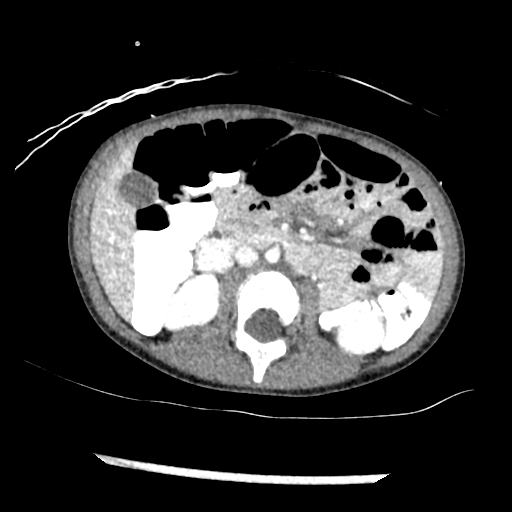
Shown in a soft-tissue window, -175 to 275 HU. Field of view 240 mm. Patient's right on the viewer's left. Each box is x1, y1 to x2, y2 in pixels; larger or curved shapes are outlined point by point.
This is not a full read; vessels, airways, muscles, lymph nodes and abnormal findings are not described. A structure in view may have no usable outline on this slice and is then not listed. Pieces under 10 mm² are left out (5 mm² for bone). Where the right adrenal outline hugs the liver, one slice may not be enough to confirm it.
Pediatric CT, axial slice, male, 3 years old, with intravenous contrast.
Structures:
Liver at outline [130, 144, 133, 145, 130, 164, 115, 183, 115, 191, 132, 210, 134, 277, 131, 313, 127, 320, 115, 308, 98, 277, 89, 234, 92, 206, 102, 177, 114, 158]. Gallbladder: x1=117 y1=171 x2=156 y2=206. The large intestine is at outline [236, 117, 273, 117, 291, 123, 294, 132, 302, 131, 312, 136, 319, 132, 343, 136, 399, 160, 403, 170, 389, 183, 373, 183, 347, 174, 320, 152, 311, 174, 282, 197, 261, 195, 241, 181, 214, 190, 214, 228, 197, 241, 191, 274, 162, 305, 159, 332, 153, 336, 143, 335, 130, 323, 136, 271, 133, 209, 154, 202, 157, 186, 151, 178, 131, 167, 135, 144, 145, 134, 163, 126]; outline [400, 281, 419, 292, 431, 303, 421, 325, 411, 338, 397, 349, 381, 350, 386, 337, 386, 318, 381, 312, 372, 308, 359, 307, 353, 310, 339, 322, 331, 334, 324, 333, 320, 328, 318, 323, 320, 313, 356, 300, 374, 298]. Right kidney at x1=161 y1=272 x2=218 y2=331. Duodenum at outline [263, 226, 272, 226, 285, 232, 292, 232, 297, 236, 298, 242, 291, 248, 284, 248, 275, 242, 263, 251, 258, 251, 249, 244, 242, 245, 235, 252, 232, 268, 223, 275, 218, 275, 208, 270, 198, 271, 195, 268, 196, 249, 200, 240, 206, 234, 218, 231, 229, 236, 245, 237, 253, 234]. Small intestine: outline [322, 156, 348, 176, 370, 184, 391, 184, 406, 169, 412, 174, 431, 204, 443, 243, 443, 270, 432, 299, 399, 279, 373, 297, 352, 299, 317, 312, 320, 280, 312, 274, 295, 273, 283, 256, 285, 250, 294, 248, 304, 238, 308, 229, 304, 225, 296, 229, 285, 220, 278, 225, 258, 225, 232, 217, 216, 228, 216, 190, 243, 184, 264, 198, 285, 198, 312, 175]. Pancreas at x1=220 y1=219 x2=257 y2=235. Spinal canal: x1=246 y1=309 x2=283 y2=343. The left kidney is at x1=336 y1=310 x2=385 y2=354. The skeleton is at outline [268, 272, 278, 272, 291, 283, 295, 289, 297, 311, 293, 320, 284, 324, 274, 309, 260, 307, 244, 322, 243, 330, 260, 343, 281, 339, 286, 345, 285, 353, 273, 359, 265, 369, 261, 381, 256, 382, 253, 379, 254, 370, 250, 357, 236, 346, 237, 301, 246, 283, 253, 277]. Outer skin contour at outline [225, 104, 309, 116, 376, 137, 414, 158, 439, 182, 461, 230, 463, 277, 447, 324, 434, 343, 416, 360, 375, 381, 322, 395, 290, 397, 235, 393, 201, 387, 164, 373, 116, 343, 95, 321, 80, 293, 68, 248, 70, 205, 86, 164, 108, 137, 131, 124, 189, 108].